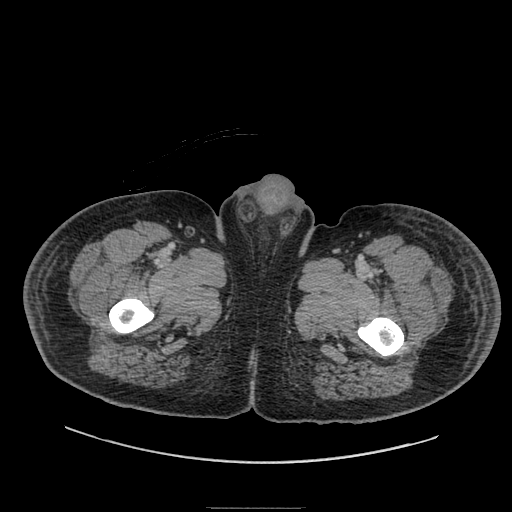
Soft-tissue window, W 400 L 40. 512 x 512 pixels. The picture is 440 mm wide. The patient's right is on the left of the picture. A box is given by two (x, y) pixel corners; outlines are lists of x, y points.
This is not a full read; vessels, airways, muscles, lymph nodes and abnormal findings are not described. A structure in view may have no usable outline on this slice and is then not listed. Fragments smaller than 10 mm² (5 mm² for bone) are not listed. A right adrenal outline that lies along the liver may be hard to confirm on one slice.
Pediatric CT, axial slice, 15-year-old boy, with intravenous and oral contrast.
On this slice:
[{"structure": "gonads (testes)", "location": ["outline (252, 183) (255, 183) (253, 188) (245, 195) (243, 199) (239, 200) (236, 197) (236, 192) (238, 188)", "(292, 195)-(303, 214)"]},
{"structure": "bones", "location": ["(109, 298)-(153, 333)", "(358, 317)-(404, 356)"]},
{"structure": "skin surface", "location": ["outline (269, 174) (278, 174) (290, 181) (315, 218) (323, 224) (334, 223) (356, 206) (405, 204) (442, 217) (471, 240) (495, 277) (501, 318) (487, 357) (470, 379) (431, 405) (389, 419) (370, 423) (280, 423) (251, 411) (225, 418) (180, 417) (121, 407) (71, 386) (46, 366) (28, 325) (22, 292) (28, 267) (36, 252) (66, 218) (102, 200) (148, 190) (187, 192) (213, 206) (217, 213) (215, 207) (235, 190)"]}]